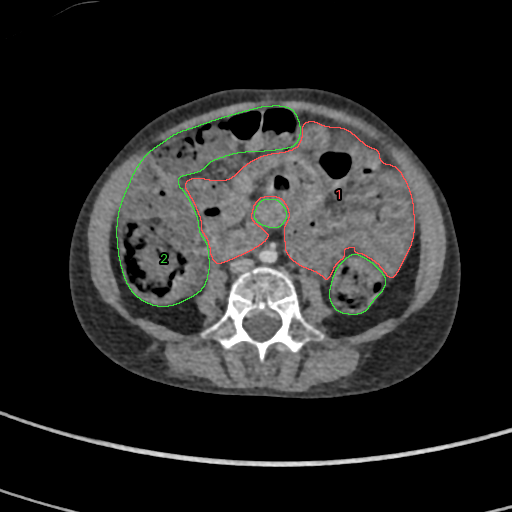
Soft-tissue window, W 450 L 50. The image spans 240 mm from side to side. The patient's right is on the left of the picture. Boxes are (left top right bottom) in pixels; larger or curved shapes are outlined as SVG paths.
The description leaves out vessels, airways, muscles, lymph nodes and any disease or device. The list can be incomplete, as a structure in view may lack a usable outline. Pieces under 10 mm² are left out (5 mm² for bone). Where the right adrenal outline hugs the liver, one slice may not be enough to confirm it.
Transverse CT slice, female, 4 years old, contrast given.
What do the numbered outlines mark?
1: small bowel
2: large bowel
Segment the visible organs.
| Structure | Location |
|---|---|
| Large bowel | outline M272 105L288 107L296 114L300 134L293 146L226 155L211 161L200 171L178 179L207 244L209 269L204 286L193 296L173 305L157 306L141 300L124 278L116 237L119 207L140 161L177 132L245 110Z; (254 199 286 227); outline M351 254H358L372 262L385 277V285L382 291L365 311L357 314L342 313L336 310L329 298V289L334 272L338 265Z |
| Small bowel | outline M308 121L350 131L376 149L380 159L395 166L405 179L413 203L414 232L411 245L393 277L387 276L370 258L355 252L353 247L344 250L343 258L327 279L293 261L285 250L284 241L288 209L275 196L261 197L251 214L254 222L268 234L265 241L227 261L216 263L212 259L208 241L201 230L200 217L185 188L186 181L191 178L225 180L260 156L291 150L298 145L302 126Z |
| Bone | outline M260 268H268L287 278L295 291L300 316L323 334L321 339L303 343L296 351H292L280 341L273 342L267 346L261 359L258 347L249 341L242 340L226 347L218 340L203 339L200 336L205 329L216 325L226 314L232 288L244 272Z with a hole M251 309L256 312L275 309L282 318V326L266 342H255L241 326L243 316Z |
| Body surface (skin) | outline M286 88L325 90L363 105L410 146L436 180L451 214L460 264L457 307L444 342L425 365L405 379L374 393L338 399L201 392L154 381L122 367L91 341L72 302L70 246L76 220L89 191L122 147L145 125L165 112L225 90Z |